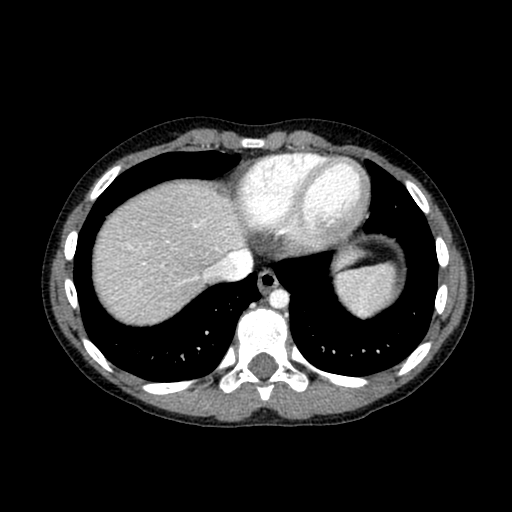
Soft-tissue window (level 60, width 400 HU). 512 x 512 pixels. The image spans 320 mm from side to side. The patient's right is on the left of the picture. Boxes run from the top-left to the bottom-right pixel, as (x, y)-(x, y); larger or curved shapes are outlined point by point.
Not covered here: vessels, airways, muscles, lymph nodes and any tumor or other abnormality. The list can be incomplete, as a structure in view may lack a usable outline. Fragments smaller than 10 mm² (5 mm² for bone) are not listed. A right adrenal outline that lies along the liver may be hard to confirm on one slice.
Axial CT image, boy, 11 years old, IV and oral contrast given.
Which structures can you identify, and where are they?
Spinal canal: (250, 354)-(275, 378)
Right lung: outline (171, 152) (218, 152) (235, 157) (236, 162) (211, 177) (170, 177) (158, 181) (125, 198) (103, 216) (89, 252) (89, 279) (97, 303) (117, 324) (142, 330) (173, 319) (210, 288) (240, 282) (252, 274) (259, 296) (250, 301) (237, 317) (231, 340) (210, 371) (194, 377) (161, 381) (147, 379) (118, 366) (92, 340) (84, 324) (74, 281) (74, 258) (80, 232) (102, 193) (131, 168) with a hole (181, 350) (186, 355) (184, 362) (178, 357); 54.9 cm²
Left lung: outline (368, 162) (398, 182) (421, 211) (435, 248) (435, 296) (427, 329) (404, 357) (377, 371) (348, 375) (322, 369) (302, 353) (290, 326) (292, 294) (278, 278) (276, 267) (286, 260) (324, 258) (328, 290) (349, 316) (362, 322) (373, 320) (400, 300) (408, 283) (408, 255) (396, 235) (370, 230) (366, 226) (372, 214) (372, 175); 56.3 cm²
Heart: outline (285, 153) (334, 155) (355, 161) (367, 176) (369, 200) (358, 225) (335, 245) (311, 253) (272, 258) (261, 255) (248, 241) (235, 191) (240, 177) (257, 161); 44.7 cm²
Esophagus: (258, 269)-(277, 296); 1.6 cm²
Liver: outline (177, 179) (214, 182) (230, 196) (250, 253) (250, 270) (239, 279) (207, 285) (159, 322) (127, 323) (106, 309) (96, 290) (93, 276) (96, 239) (108, 216) (119, 206) (152, 187); 65.5 cm²
Spleen: outline (385, 261) (394, 262) (397, 266) (397, 291) (393, 300) (385, 308) (369, 317) (360, 317) (354, 314) (338, 297) (333, 286) (333, 277) (339, 272); 10.8 cm²
Bones: (64, 231)-(77, 259); (65, 279)-(76, 307); outline (84, 340) (90, 342) (101, 353) (111, 370) (110, 371) (103, 367) (88, 353) (84, 346); outline (116, 166) (119, 166) (117, 174) (108, 185) (96, 197) (92, 199) (90, 195) (96, 184) (107, 172); (143, 382)-(190, 394); outline (260, 308) (271, 310) (283, 318) (286, 326) (284, 347) (287, 360) (307, 380) (307, 385) (302, 391) (295, 390) (285, 381) (270, 381) (279, 366) (274, 357) (265, 351) (254, 355) (247, 364) (247, 368) (257, 378) (257, 381) (244, 381) (229, 392) (225, 392) (220, 387) (222, 379) (234, 369) (239, 360) (238, 327) (241, 319) (251, 311); (220, 348)-(235, 367); (242, 139)-(263, 146); (258, 385)-(273, 400); outline (294, 347) (297, 349) (305, 361) (317, 370) (341, 376) (361, 378) (366, 382) (358, 387) (347, 387) (335, 384) (329, 378) (315, 371) (306, 364) (293, 359) (292, 350); outline (425, 343) (429, 343) (430, 347) (424, 357) (411, 369) (405, 373) (400, 374) (400, 370) (411, 354) (419, 346); outline (407, 182) (414, 184) (423, 194) (428, 205) (427, 212) (425, 212) (413, 198) (408, 190) (406, 184); (435, 285)-(447, 313); (436, 238)-(448, 266)
Skin surface: outline (190, 116) (208, 116) (244, 124) (266, 124) (296, 118) (349, 124) (401, 151) (431, 179) (451, 209) (467, 244) (473, 268) (474, 293) (469, 319) (459, 341) (439, 368) (413, 392) (346, 423) (206, 427) (158, 417) (123, 401) (96, 385) (73, 362) (48, 322) (41, 292) (44, 254) (58, 215) (78, 181) (109, 151) (152, 126)